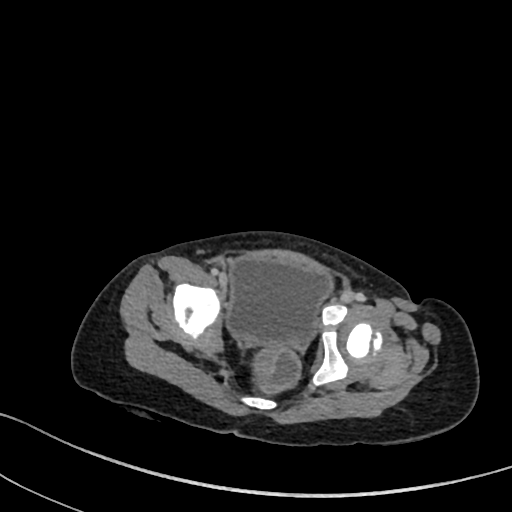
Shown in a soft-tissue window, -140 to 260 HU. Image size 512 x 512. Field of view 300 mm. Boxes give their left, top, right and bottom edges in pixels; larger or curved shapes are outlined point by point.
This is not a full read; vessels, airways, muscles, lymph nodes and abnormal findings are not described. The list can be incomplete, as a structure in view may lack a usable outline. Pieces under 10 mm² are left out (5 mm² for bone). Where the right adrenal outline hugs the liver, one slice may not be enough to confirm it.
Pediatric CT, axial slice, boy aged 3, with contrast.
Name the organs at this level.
Urinary bladder, rectum and left femoral head.
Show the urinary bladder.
Outline (238, 256) (282, 258) (331, 274) (333, 290) (319, 308) (314, 335) (306, 346) (292, 348) (253, 341) (234, 335) (228, 329) (229, 264).
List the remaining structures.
Rectum: left=250, top=346, right=301, bottom=395
Left femoral head: left=346, top=322, right=371, bottom=358; left=373, top=331, right=382, bottom=355
Other bones: left=174, top=284, right=219, bottom=336; left=245, top=398, right=273, bottom=407; outline (325, 332) (333, 332) (335, 334) (335, 344) (341, 358) (347, 367) (347, 371) (342, 378) (317, 384) (314, 382) (314, 377) (324, 360) (323, 335); left=322, top=306, right=346, bottom=324
Outer skin contour: outline (254, 230) (287, 232) (340, 248) (394, 279) (414, 303) (435, 299) (451, 306) (464, 320) (477, 357) (479, 388) (468, 414) (453, 428) (418, 441) (381, 446) (294, 448) (213, 433) (137, 407) (113, 405) (76, 381) (70, 360) (78, 328) (102, 289) (124, 267) (145, 254) (175, 244)